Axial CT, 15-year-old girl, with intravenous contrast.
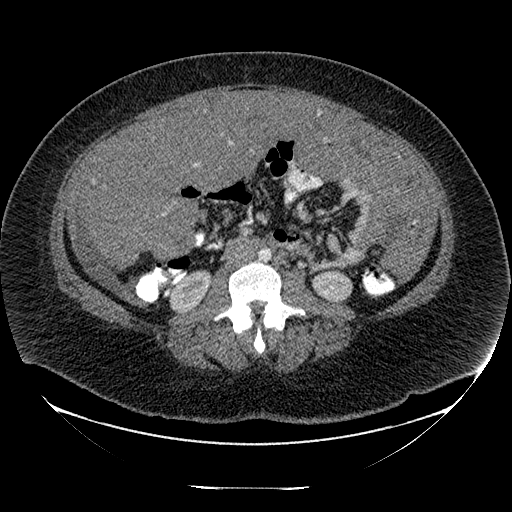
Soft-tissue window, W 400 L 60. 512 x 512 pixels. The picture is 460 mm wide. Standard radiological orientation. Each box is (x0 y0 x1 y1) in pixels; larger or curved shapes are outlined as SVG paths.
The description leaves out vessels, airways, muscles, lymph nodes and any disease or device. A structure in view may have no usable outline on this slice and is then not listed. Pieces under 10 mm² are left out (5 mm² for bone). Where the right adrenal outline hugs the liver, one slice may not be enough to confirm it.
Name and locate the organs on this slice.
Large intestine: outline M185 254H190L191 261L189 270L173 284L162 298L151 302H146L136 294L134 288L137 279L143 273L150 270L154 263L166 258Z; outline M367 262L375 264L385 270L395 282L396 288L393 291L379 297H370L361 284V278L363 275L365 264Z. Right kidney at outline M199 270H205L209 272L211 276L210 283L205 294L201 300L190 310L184 312L173 310L170 305V296L173 289L183 278Z. Small intestine at outline M242 176H246L254 191V222L251 225L237 226V222L239 220L248 216L246 206L241 203L183 198L178 195L179 186L181 184L193 183L205 190L215 191Z; outline M198 229L204 231L206 233V237L204 241L195 248L194 234Z; outline M218 238H221L225 241V249L223 251L217 249H204V247L208 243L215 242Z; outline M291 138L296 141V159L298 164L307 171L321 176L325 182L319 187L299 195L293 202L291 208L286 210L283 200L284 183L281 179L273 181L270 178L262 156L278 139L287 140Z; outline M340 180L353 184L376 200L377 227L363 259L358 264L310 272L304 257L270 245L266 235L281 224H298L307 228L315 238L322 232V243L306 244L319 259L333 257L326 242V237L331 233L338 236L341 247L345 250L350 243V229L359 210L356 202L351 200L332 215L320 218L315 216L318 208L332 209L339 202L343 194L338 185Z. Left kidney: outline M325 271H338L343 273L350 279L352 283V288L349 295L346 298L340 301H329L315 291L311 280L317 274Z. Bones at outline M255 262L269 266L277 273L281 284V301L287 306L303 310L304 314H290L284 319L283 327L280 330L267 327L263 321L264 307L267 302L254 299L247 304L251 311L252 324L238 333L234 330L233 323L228 316L215 318L232 305L229 291V280L232 274L243 266Z; outline M259 329L264 343V349L261 352H259L254 346V340Z. Skin surface: outline M246 50L310 54L371 72L428 107L459 142L490 194L511 266V287L500 331L488 362L476 377L457 381L431 393L415 395L386 411L339 423L289 425L263 419L237 423H193L129 411L103 401L49 371L30 365L22 358L2 294L1 222L12 189L41 140L79 102L127 74L186 56Z.